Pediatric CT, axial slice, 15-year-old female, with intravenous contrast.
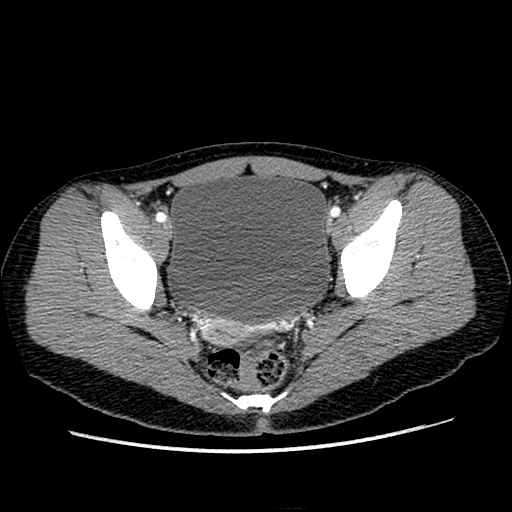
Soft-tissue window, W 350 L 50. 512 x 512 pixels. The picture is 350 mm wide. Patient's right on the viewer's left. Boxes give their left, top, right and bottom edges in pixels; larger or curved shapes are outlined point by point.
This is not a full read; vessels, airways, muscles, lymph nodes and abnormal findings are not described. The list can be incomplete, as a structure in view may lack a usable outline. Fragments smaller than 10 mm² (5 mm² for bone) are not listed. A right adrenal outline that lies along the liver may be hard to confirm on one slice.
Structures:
[{"structure": "urinary bladder", "location": ["outline (246, 176) (299, 180) (315, 187) (325, 201) (323, 229) (329, 264) (326, 289) (311, 305) (266, 321) (241, 321) (187, 309) (174, 300) (169, 287) (174, 244) (171, 208) (175, 196) (192, 184)"]},
{"structure": "uterus and cervix", "location": ["left=200, top=317, right=249, bottom=345"]},
{"structure": "rectum", "location": ["outline (266, 337) (273, 338) (277, 350) (288, 362) (287, 375) (279, 386) (260, 392) (240, 391) (220, 385) (206, 374) (204, 357) (207, 353) (229, 346) (236, 346) (246, 351) (257, 340)"]},
{"structure": "bones", "location": ["outline (107, 211) (117, 215) (125, 233) (147, 252) (155, 263) (157, 278) (154, 300) (146, 309) (137, 308) (131, 304) (120, 293) (111, 278) (101, 229) (101, 217)", "outline (284, 392) (286, 393) (285, 395) (275, 401) (270, 406) (269, 410) (266, 412) (263, 411) (260, 405) (249, 405) (245, 409) (238, 407) (231, 400) (222, 394) (224, 393) (236, 400) (241, 396) (255, 394) (267, 394) (271, 398) (275, 398)", "outline (392, 200) (400, 203) (402, 215) (396, 231) (388, 270) (381, 281) (365, 296) (354, 297) (345, 286) (341, 253) (350, 242) (379, 218)"]},
{"structure": "skin surface", "location": ["outline (248, 141) (303, 144) (360, 158) (416, 164) (437, 173) (464, 192) (487, 221) (510, 269) (510, 296) (494, 343) (442, 381) (414, 391) (371, 415) (310, 435) (263, 437) (253, 441) (184, 439) (153, 433) (89, 409) (37, 380) (26, 367) (16, 344) (1, 296) (0, 272) (2, 258) (32, 209) (55, 190) (84, 174) (135, 166) (201, 146)"]}]